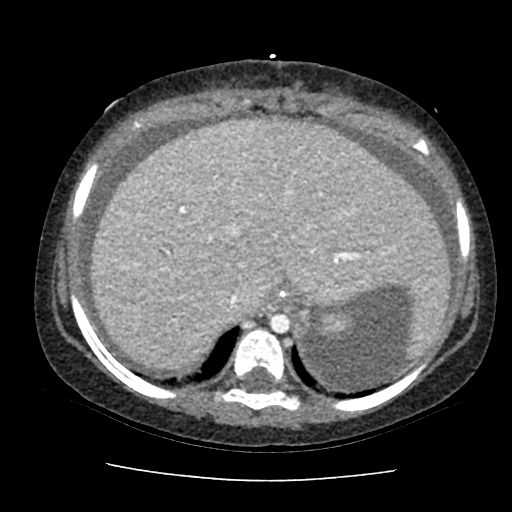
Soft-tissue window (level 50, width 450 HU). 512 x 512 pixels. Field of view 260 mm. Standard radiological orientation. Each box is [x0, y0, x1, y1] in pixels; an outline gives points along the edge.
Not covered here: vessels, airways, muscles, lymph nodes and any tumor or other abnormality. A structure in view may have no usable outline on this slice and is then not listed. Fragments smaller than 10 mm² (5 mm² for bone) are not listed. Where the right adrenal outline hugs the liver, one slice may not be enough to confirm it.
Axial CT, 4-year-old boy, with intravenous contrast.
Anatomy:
[{"structure": "liver", "location": ["outline 250,117 300,120 327,126 380,160 423,198 445,242 451,285 441,326 418,359 406,357 412,294 399,286 372,289 336,305 307,306 293,283 276,283 267,292 261,312 223,328 202,358 180,371 157,371 139,365 124,355 105,334 92,298 90,251 100,217 116,189 147,155 160,146 209,123"]},
{"structure": "right lung", "location": ["outline 232,330 236,331 235,340 225,362 217,370 214,370 213,367 208,367 207,362 215,351 220,339"]},
{"structure": "spinal canal", "location": ["outline 256,370 263,370 270,377 270,385 266,391 254,391 249,387 249,375"]},
{"structure": "esophagus", "location": ["outline 281,284 291,285 297,291 298,294 298,301 296,305 293,309 287,312 282,312 275,309 270,304 268,299 270,292 275,287"]},
{"structure": "stomach", "location": ["outline 326,311 343,312 350,314 354,319 353,331 349,335 338,339 333,339 321,335 315,328 314,321 319,313"]},
{"structure": "skeleton", "location": ["outline 73,296 83,310 98,339 116,361 134,375 153,386 174,394 174,396 157,398 145,395 136,391 115,376 101,362 84,337 74,313", "outline 93,165 96,166 96,171 94,174 91,187 89,189 81,212 77,216 75,216 73,212 73,206 76,192 85,174", "outline 233,389 239,389 249,394 270,394 279,391 284,394 284,397 282,398 283,400 287,398 295,398 298,402 298,405 295,409 289,409 280,405 267,405 262,408 255,409 238,401 226,401 222,397 224,394", "outline 255,330 267,332 278,342 283,359 283,369 281,376 278,379 262,365 255,365 241,375 238,375 235,371 235,358 238,347 241,341 250,332", "outline 422,366 414,379 401,391 377,405 366,409 353,411 342,410 335,406 337,403 342,401 362,398 379,392 402,380", "[414, 140, 427, 153]", "outline 458,202 461,204 465,212 469,227 469,249 465,256 462,254 461,251 457,227 456,207"]},
{"structure": "outer skin contour", "location": ["outline 244,59 313,62 381,82 427,111 463,158 479,192 491,231 496,274 495,314 489,343 480,364 455,393 438,405 387,427 339,441 296,447 237,447 179,437 112,413 76,393 49,363 35,321 36,262 47,209 73,151 106,108 132,90 175,72"]}]